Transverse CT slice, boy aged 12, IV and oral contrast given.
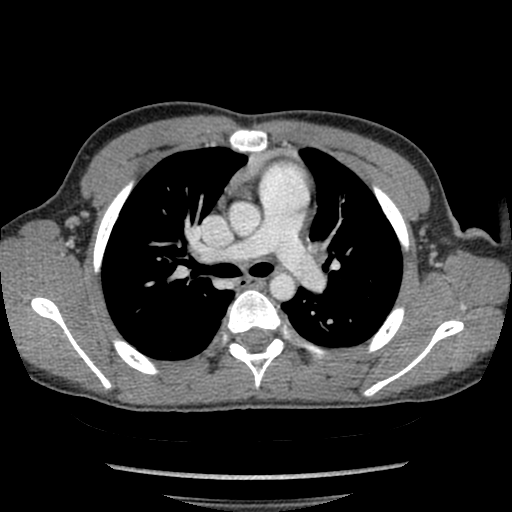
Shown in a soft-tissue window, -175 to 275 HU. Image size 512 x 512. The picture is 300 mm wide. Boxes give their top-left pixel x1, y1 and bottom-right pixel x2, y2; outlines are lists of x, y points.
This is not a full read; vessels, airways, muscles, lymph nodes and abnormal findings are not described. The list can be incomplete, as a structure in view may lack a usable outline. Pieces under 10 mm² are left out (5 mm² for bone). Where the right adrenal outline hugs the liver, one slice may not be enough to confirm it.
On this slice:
The spinal canal is at x1=243 y1=328 x2=267 y2=350. Right lung: outline [204, 148, 226, 148, 246, 160, 227, 180, 201, 219, 203, 191, 199, 194, 193, 219, 190, 208, 187, 208, 183, 218, 183, 238, 178, 235, 169, 241, 151, 239, 147, 245, 159, 248, 174, 246, 183, 250, 182, 254, 173, 256, 177, 262, 164, 280, 167, 284, 184, 280, 188, 286, 194, 280, 206, 278, 215, 289, 229, 290, 232, 295, 213, 336, 198, 353, 179, 359, 160, 359, 142, 352, 114, 322, 102, 285, 104, 254, 114, 225, 140, 181, 165, 158] with a hole [162, 254, 174, 261, 171, 264, 165, 259, 158, 262, 155, 257] with a hole [150, 279, 156, 283, 144, 288, 142, 284]; about 59.9 cm² on this slice. The left lung is at outline [306, 148, 330, 156, 367, 187, 399, 245, 401, 279, 395, 299, 375, 331, 352, 345, 321, 345, 311, 341, 297, 331, 282, 307, 300, 288, 312, 296, 315, 304, 316, 298, 328, 286, 330, 273, 342, 266, 329, 246, 342, 223, 345, 198, 341, 195, 338, 198, 337, 221, 330, 232, 323, 239, 312, 239, 310, 231, 318, 212, 318, 188, 301, 155]; about 44.3 cm² on this slice. Thymus: outline [275, 148, 287, 148, 296, 150, 297, 155, 303, 165, 293, 157, 281, 155, 271, 157, 265, 160, 249, 178, 237, 187, 225, 199, 224, 206, 222, 208, 220, 207, 217, 204, 221, 196, 225, 193, 225, 187, 229, 184, 234, 174, 248, 164, 250, 154]; about 3.7 cm² on this slice. Esophagus at x1=237 y1=278 x2=266 y2=287. Skeleton at outline [36, 297, 48, 299, 56, 306, 71, 336, 91, 362, 109, 382, 109, 387, 107, 388, 102, 383, 98, 376, 77, 352, 64, 332, 63, 328, 51, 318, 41, 316, 34, 310, 31, 305, 31, 302]; outline [130, 183, 131, 187, 117, 213, 117, 216, 111, 227, 103, 249, 99, 266, 97, 270, 95, 270, 93, 262, 94, 246, 101, 221, 114, 199]; outline [117, 341, 122, 341, 126, 343, 145, 357, 156, 370, 155, 373, 144, 373, 128, 364, 117, 352, 114, 344]; x1=228 y1=290 x2=280 y2=332; x1=230 y1=130 x2=265 y2=151; outline [275, 339, 278, 339, 282, 342, 281, 351, 268, 364, 263, 372, 259, 384, 256, 386, 253, 372, 245, 362, 238, 359, 230, 352, 230, 345, 236, 343, 243, 347, 249, 354, 259, 354, 265, 352, 268, 346]; outline [451, 320, 460, 321, 463, 324, 463, 328, 454, 334, 438, 340, 430, 348, 429, 351, 407, 371, 388, 382, 372, 394, 365, 394, 365, 392, 368, 389, 378, 382, 395, 375, 409, 365, 427, 347, 439, 326, 444, 322]; outline [399, 308, 403, 310, 403, 317, 396, 332, 385, 344, 371, 351, 370, 345, 373, 338, 390, 314, 394, 310]; outline [374, 188, 377, 188, 384, 193, 400, 213, 408, 235, 407, 246, 405, 246, 402, 243, 391, 222, 384, 212, 375, 193]. Outer skin contour at outline [179, 100, 253, 114, 283, 110, 348, 114, 388, 127, 418, 147, 433, 166, 449, 206, 462, 224, 510, 233, 510, 299, 495, 345, 478, 379, 454, 395, 417, 403, 348, 409, 193, 412, 121, 409, 55, 391, 35, 380, 20, 355, 1, 299, 1, 227, 54, 193, 82, 145, 104, 123, 135, 108].